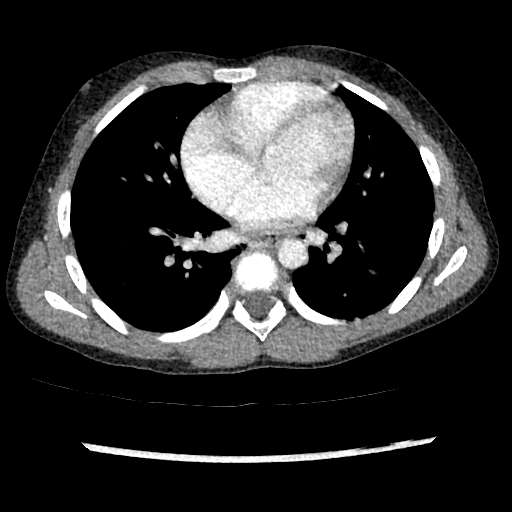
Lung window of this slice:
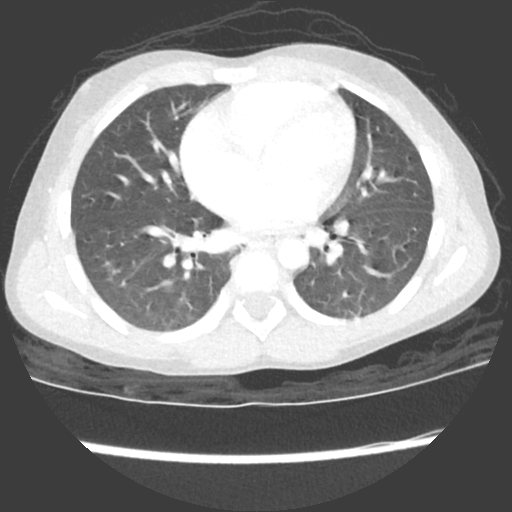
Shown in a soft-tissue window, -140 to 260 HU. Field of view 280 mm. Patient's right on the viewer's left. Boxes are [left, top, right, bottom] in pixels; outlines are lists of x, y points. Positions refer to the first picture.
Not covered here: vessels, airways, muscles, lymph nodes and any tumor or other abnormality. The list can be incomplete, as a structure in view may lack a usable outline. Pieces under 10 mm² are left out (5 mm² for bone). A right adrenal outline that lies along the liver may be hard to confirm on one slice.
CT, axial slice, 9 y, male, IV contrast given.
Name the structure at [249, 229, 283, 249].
Esophagus.
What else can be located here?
Right lung: outline 181,84 225,84 227,88 197,109 181,134 178,154 168,151 155,138 153,148 156,151 161,148 166,153 174,170 181,174 189,198 216,214 224,225 205,234 196,229 190,236 164,225 148,225 143,229 151,236 163,238 160,240 164,244 168,241 185,255 181,260 185,280 194,266 200,270 203,268 191,257 195,254 197,258 200,252 229,253 230,275 211,306 198,319 178,329 156,331 127,321 90,282 78,256 76,237 70,224 72,189 86,153 118,115 149,92 with a hole 143,171 155,180 153,184 144,179 with a hole 163,171 172,181 171,190 161,176 with a hole 172,251 176,254 176,263 167,268 161,262; area 73.9 cm²
Heart: outline 265,79 317,82 344,103 353,121 351,160 339,193 314,221 298,227 236,226 194,195 182,170 181,140 193,118 235,88; area 62.5 cm²
Vertebral canal: [245, 291, 271, 315]
Left lung: outline 342,88 384,112 403,131 419,153 433,195 431,228 423,258 415,272 381,308 350,318 333,317 317,311 300,296 294,285 294,275 310,262 311,248 322,253 329,266 344,251 340,241 331,238 319,221 344,188 354,159 356,124 352,110 339,93 with a hole 368,161 372,176 363,180 361,174 with a hole 382,169 389,178 387,181 377,179 with a hole 338,219 345,219 349,224 346,236 339,236 333,231 with a hole 355,237 362,240 365,254 359,250 with a hole 365,265 384,275 370,274 365,269; area 51.4 cm²
Bone: outline 46,290 56,293 74,308 85,314 86,317 83,318 67,310 62,310 53,307 44,295 44,292; [57, 191, 69, 236]; outline 66,256 72,256 81,268 86,283 86,289 84,293 80,291 73,282 67,270 65,262; outline 92,299 97,299 105,304 123,322 127,332 122,333 118,331 104,320 95,310 92,304; outline 140,86 144,87 142,92 125,106 105,126 96,132 96,127 102,118 116,104; outline 222,291 225,292 228,298 228,305 217,324 212,329 193,338 180,342 164,342 158,339 160,336 164,334 182,330 201,320 216,305; [215, 68, 255, 82]; outline 237,301 241,303 248,313 249,319 254,323 261,323 267,320 269,318 270,310 277,301 280,301 282,303 285,312 281,319 266,334 265,338 261,340 256,334 235,318 233,311; [236, 252, 277, 290]; outline 290,287 294,289 297,296 309,308 323,316 337,321 338,323 323,324 304,317 289,300; outline 343,81 354,84 373,94 380,99 387,108 384,109 352,91 342,83; outline 416,277 420,278 420,282 415,293 407,303 399,310 394,313 390,313 389,309 395,299 402,290; outline 421,146 427,148 436,159 440,172 440,180 437,185 432,181 422,159 420,152; [429, 218, 444, 257]; outline 462,246 465,247 466,254 461,265 456,270 446,276 437,285 435,285 434,280 443,271 454,253
Body surface (skin): outline 304,44 350,50 393,67 427,99 467,150 479,174 498,245 494,274 473,302 436,325 334,365 264,367 213,374 169,374 104,363 40,337 19,321 8,302 5,283 20,213 54,129 75,94 88,80 121,62 153,52 185,51 237,58